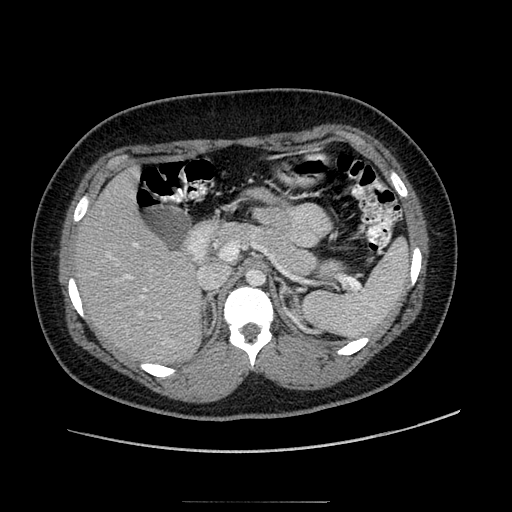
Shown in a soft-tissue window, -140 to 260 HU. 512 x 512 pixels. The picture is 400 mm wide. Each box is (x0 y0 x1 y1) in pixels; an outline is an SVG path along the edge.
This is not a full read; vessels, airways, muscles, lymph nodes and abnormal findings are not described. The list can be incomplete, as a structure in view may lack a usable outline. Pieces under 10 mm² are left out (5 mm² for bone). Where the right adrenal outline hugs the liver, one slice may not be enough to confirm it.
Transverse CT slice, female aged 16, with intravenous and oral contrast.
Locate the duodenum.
At (184 218 219 264); area 6.4 cm².
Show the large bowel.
Outline M201 157L212 159L218 167L215 181L203 197L197 200L152 203L138 207L137 191L142 170L147 164L185 161Z; outline M341 146L352 149L361 159L369 162L384 183L394 192L401 206V219L393 228L389 243L380 251H374L367 245L360 222L362 211L358 201L349 191L351 180L336 165L335 156Z; area 40.2 cm².
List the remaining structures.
- Vertebral canal: (242 324 259 338)
- Liver: outline M132 166L140 167L135 194L139 224L168 253L184 256L196 269L194 277L201 292V338L193 354L181 361L148 362L125 354L95 326L80 295L76 246L82 222L108 184Z; area 96.4 cm²
- Gallbladder: (139 205 191 252); area 10.2 cm²
- Spleen: outline M399 237L405 240L408 248L407 272L394 305L377 326L362 335L347 337L326 331L305 316L302 304L311 292L323 290L348 295L361 290L377 263Z; area 30.2 cm²
- Stomach: (275 153 328 186); (316 259 344 278); area 11.4 cm²
- Pancreas: outline M226 222L249 223L274 232L312 254L317 263L310 272L299 275L284 267L264 245L256 241L244 239H232L226 242L219 241L216 238V232Z; area 13.0 cm²
- Small bowel: outline M253 186H263L294 206L305 202H312L321 206L331 220V230L315 245L303 247L277 231L255 222L250 216L249 207H259L265 204L239 195L242 190Z; area 18.9 cm²
- Right adrenal: (203 292 216 336); area 2.9 cm²
- Left adrenal: outline M275 277L281 278L295 294L299 303V309L296 306L293 297L288 293L283 294L285 305L282 304L279 294V288L281 283L278 280H276L274 278Z; area 1.7 cm²
- Left kidney: (290 306 303 323)
- Bone: outline M71 279L74 281L80 297L83 312L81 315L74 307L69 295L68 284Z; (74 197 87 220); (142 363 173 377); (224 287 272 365); outline M360 338H366L367 341L357 351L348 355L338 353L340 349L351 341Z; outline M393 173L397 175L405 186L407 191L405 195H400L395 188L391 178Z; (410 248 421 283)
- Body surface (skin): outline M262 88L323 90L360 100L390 118L421 149L435 169L453 213L457 265L449 306L430 348L412 370L376 393L344 405L291 417L233 421L182 419L131 407L83 386L63 369L52 353L38 319L32 290V230L40 200L56 169L88 131L127 108L174 96Z